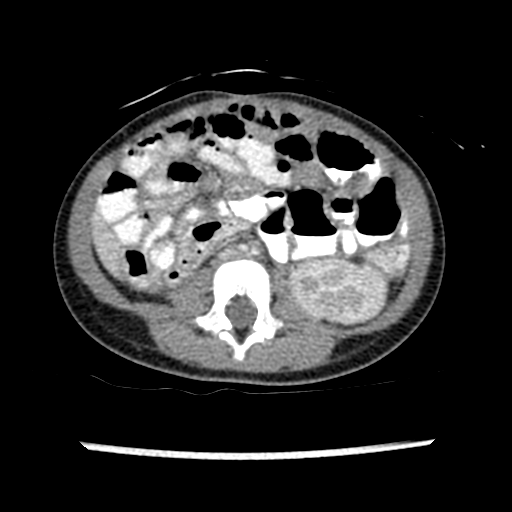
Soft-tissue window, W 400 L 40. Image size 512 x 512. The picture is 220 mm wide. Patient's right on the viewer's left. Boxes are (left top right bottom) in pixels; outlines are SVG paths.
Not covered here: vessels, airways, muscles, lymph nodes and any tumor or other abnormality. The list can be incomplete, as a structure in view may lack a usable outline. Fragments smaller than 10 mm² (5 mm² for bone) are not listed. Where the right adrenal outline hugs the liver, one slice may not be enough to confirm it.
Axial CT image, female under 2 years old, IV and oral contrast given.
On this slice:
Liver at outline M95 213H97L104 220L118 242L119 276L114 275L104 267L96 251L92 233V218Z. Small intestine: outline M231 103L296 112L348 133L368 146L379 156L391 176L397 202L410 223L408 237L354 254L279 263L269 257L251 223L244 217H207L186 229L171 268L164 272L155 269L139 247L126 246L119 241L100 212L97 198L104 179L136 137L200 110Z. Large intestine at outline M225 219H244L248 226L224 240L175 286L168 290L150 292L124 282L120 257L123 248L140 252L149 271L165 272L176 260L184 233L191 225L200 221Z; outline M404 244L410 248L411 252L405 267L402 272L398 275L389 274L369 259V253L374 249Z. Left kidney: outline M335 258L371 268L383 278L386 299L376 317L354 325L330 323L312 316L293 297L289 274L296 265Z. Bones at outline M236 260H251L264 269L269 284V314L275 321L281 323L272 337H265L262 342L252 343L244 351L241 359L234 356V347L221 339L218 332L207 330L196 321L198 317L205 316L212 309L215 301L214 276L218 268Z with a hole M237 292L239 294L245 292L258 309L253 326L255 331L240 346L226 331L231 324L224 314V305Z. The skin surface is at outline M198 90H215L235 96L299 92L322 98L384 130L421 169L439 206L445 236V263L431 308L415 330L390 353L362 369L319 383L291 387L212 383L169 375L125 359L93 339L73 317L58 285L52 251L56 218L68 187L84 163L129 120L157 104Z.